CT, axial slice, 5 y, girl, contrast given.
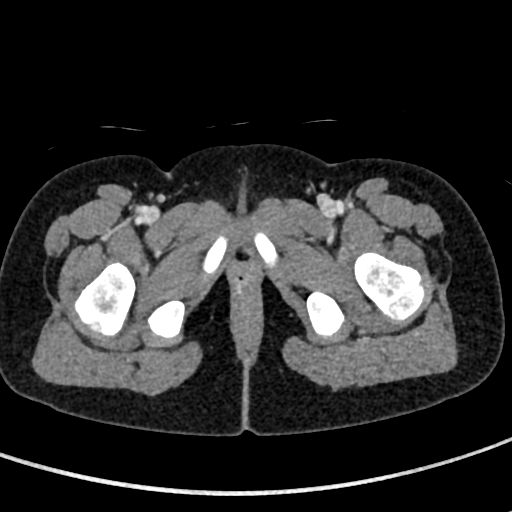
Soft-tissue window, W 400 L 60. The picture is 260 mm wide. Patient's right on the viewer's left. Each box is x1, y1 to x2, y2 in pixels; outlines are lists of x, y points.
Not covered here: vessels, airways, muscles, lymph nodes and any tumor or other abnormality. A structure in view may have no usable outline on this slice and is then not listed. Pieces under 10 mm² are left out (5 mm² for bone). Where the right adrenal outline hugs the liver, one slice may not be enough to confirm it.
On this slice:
- Right proximal femur: outline [115, 262, 123, 265, 129, 271, 135, 284, 135, 291, 120, 329, 115, 333, 103, 335, 92, 331, 83, 324, 78, 316, 76, 302, 81, 291, 108, 265]
- Left proximal femur: outline [365, 253, 379, 254, 419, 273, 421, 278, 419, 284, 424, 293, 421, 302, 410, 315, 400, 320, 390, 317, 361, 288, 354, 273, 354, 264, 356, 259]
- Other bones: x1=149 y1=301 x2=183 y2=337; x1=204 y1=239 x2=225 y2=271; x1=255 y1=234 x2=275 y2=263; x1=307 y1=292 x2=343 y2=335
- Skin surface: outline [253, 143, 290, 146, 333, 161, 385, 158, 412, 163, 439, 175, 462, 196, 491, 248, 505, 315, 501, 353, 490, 374, 480, 384, 433, 407, 368, 425, 306, 435, 240, 435, 204, 439, 87, 421, 28, 400, 1, 382, 1, 251, 25, 206, 43, 184, 70, 166, 104, 156, 131, 154, 160, 164, 171, 164, 204, 148]